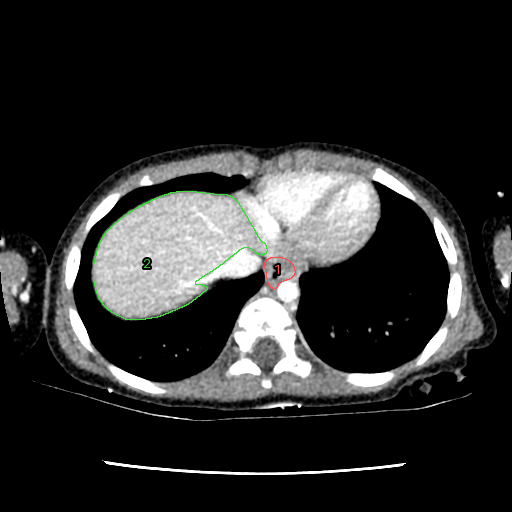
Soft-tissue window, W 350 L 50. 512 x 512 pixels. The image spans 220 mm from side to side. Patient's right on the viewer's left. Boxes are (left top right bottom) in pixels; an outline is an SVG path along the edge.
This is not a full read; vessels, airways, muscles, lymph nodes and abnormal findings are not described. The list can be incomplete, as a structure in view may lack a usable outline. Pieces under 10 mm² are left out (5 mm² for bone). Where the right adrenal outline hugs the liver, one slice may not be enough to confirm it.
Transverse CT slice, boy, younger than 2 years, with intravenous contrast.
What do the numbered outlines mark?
1: esophagus
2: liver
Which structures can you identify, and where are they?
Right lung: outline M197 173L240 176L243 181L226 192L177 190L139 203L102 232L91 260L90 280L95 297L111 315L125 321L158 318L187 306L221 282L257 273L263 276L259 289L241 307L221 351L207 367L181 379L155 381L122 369L96 348L78 312L74 283L88 234L122 197L137 188Z
Liver: outline M176 191L232 196L265 243L267 251L261 255L248 247L240 249L197 280L196 284L207 289L182 307L157 317L125 319L108 310L96 293L93 263L98 244L104 233L125 214L154 198Z
Heart: outline M284 170L344 171L366 178L379 203L377 220L368 238L350 254L333 262L306 259L267 243L243 208L237 192L252 189L266 172Z
Spinal canal: (249 338 281 368)
Esophagus: (264 257 295 289)
Left lung: outline M377 183L412 201L427 216L449 272L445 315L435 333L410 360L385 371H345L322 360L304 337L296 319L300 278L310 270L341 264L367 245L381 214Z
Bones: (65 246 80 288); (69 309 91 350); outline M112 194L119 195L113 206L87 230L86 224L94 210L108 196Z; outline M110 366H113L129 374L142 378L164 391L160 393H152L133 387L118 379L111 371Z; (140 176 151 184); (229 358 260 375); outline M260 298L272 299L287 312L291 323L283 328L295 331L293 341L295 356L310 366L309 373L306 376L303 377L287 370L279 373L274 372V367L286 354L273 335L258 336L249 350L243 352L240 349L234 336L236 332L245 330L239 325L240 316L248 305Z; (262 380 271 387); (348 372 392 386); outline M378 168L404 185L411 192L414 198L412 199L399 193L387 185L374 179L373 176L376 169Z; (417 328 447 364); (434 218 456 263); (447 273 461 317)
Skin surface: outline M222 142L258 147L288 142H331L351 146L386 158L424 178L447 199L472 230L492 220L510 221V297L497 310L491 338L456 373L416 383L386 401L321 409L268 403L255 411L176 409L121 397L80 382L46 349L19 341L1 307L4 303L0 282L2 232H17L50 244L62 234L84 201L121 168L160 152Z